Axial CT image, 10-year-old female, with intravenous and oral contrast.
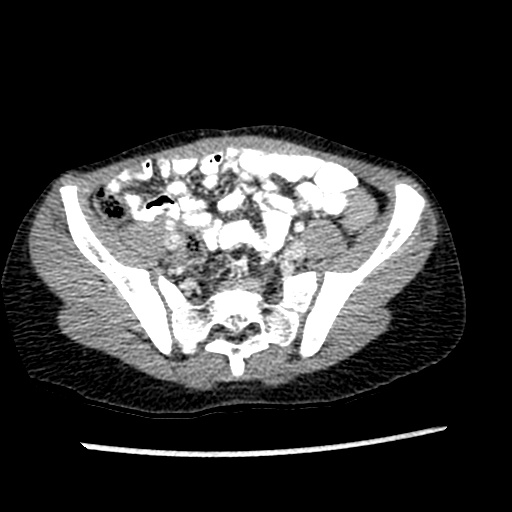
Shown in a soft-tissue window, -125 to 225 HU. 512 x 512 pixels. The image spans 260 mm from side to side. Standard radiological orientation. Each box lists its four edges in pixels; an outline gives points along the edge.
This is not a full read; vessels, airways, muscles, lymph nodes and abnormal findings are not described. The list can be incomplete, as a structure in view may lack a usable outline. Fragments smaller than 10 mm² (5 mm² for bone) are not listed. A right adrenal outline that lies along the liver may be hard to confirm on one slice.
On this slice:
Large intestine: left=93, top=184, right=128, bottom=224; left=162, top=226, right=206, bottom=274; left=341, top=187, right=378, bottom=234
Small intestine: outline (225, 145) (257, 146) (323, 158) (347, 169) (356, 177) (358, 184) (346, 191) (343, 209) (337, 215) (307, 211) (295, 214) (289, 221) (283, 244) (269, 258) (261, 257) (249, 242) (228, 250) (218, 246) (210, 251) (197, 229) (182, 225) (171, 217) (134, 221) (125, 202) (107, 186) (108, 181) (126, 166) (151, 158) (151, 177) (124, 181) (121, 185) (124, 191) (159, 194) (170, 181) (180, 180) (196, 198) (207, 202) (204, 210) (223, 222) (246, 217) (261, 235) (264, 232) (262, 218) (249, 193) (237, 209) (221, 211) (216, 206) (237, 185) (237, 178) (230, 169) (222, 172) (211, 191) (203, 186) (204, 174) (197, 166) (185, 175) (173, 173) (163, 179) (156, 163) (158, 158) (194, 154)
Skeleton: outline (64, 186) (75, 187) (87, 224) (119, 263) (144, 271) (156, 290) (161, 278) (174, 285) (207, 322) (212, 319) (214, 296) (236, 288) (259, 296) (257, 307) (267, 322) (284, 297) (285, 281) (312, 274) (315, 290) (308, 308) (298, 314) (294, 336) (285, 345) (270, 343) (245, 357) (243, 370) (238, 375) (233, 373) (225, 354) (210, 351) (207, 346) (216, 340) (235, 345) (245, 342) (261, 332) (255, 321) (238, 329) (215, 323) (191, 351) (185, 351) (174, 337) (169, 351) (161, 351) (113, 282) (74, 242) (62, 200) (61, 189); outline (400, 184) (411, 187) (423, 199) (415, 225) (398, 250) (379, 263) (354, 288) (340, 308) (319, 348) (310, 355) (303, 355) (301, 346) (306, 319) (326, 276) (330, 273) (353, 272) (371, 256) (388, 229) (396, 203) (396, 188)
Outer skin contour: outline (253, 125) (281, 125) (317, 134) (397, 162) (426, 183) (449, 225) (465, 292) (465, 325) (452, 351) (421, 371) (337, 401) (307, 405) (239, 405) (186, 414) (154, 414) (115, 407) (36, 378) (20, 354) (1, 299) (1, 265) (21, 221) (43, 189) (67, 170) (168, 134) (199, 128)